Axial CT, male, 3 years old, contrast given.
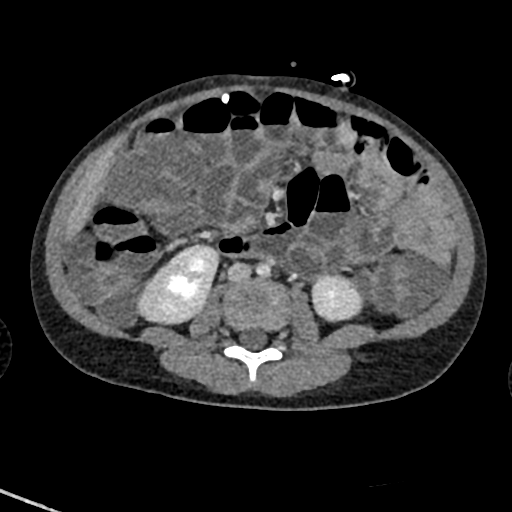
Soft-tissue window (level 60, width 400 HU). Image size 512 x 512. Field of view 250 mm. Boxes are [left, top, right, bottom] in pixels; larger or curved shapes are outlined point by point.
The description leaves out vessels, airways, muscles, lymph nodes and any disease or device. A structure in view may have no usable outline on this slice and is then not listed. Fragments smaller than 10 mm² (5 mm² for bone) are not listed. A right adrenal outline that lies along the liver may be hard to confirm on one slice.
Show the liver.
Outline 120,137 120,143 111,157 85,222 73,236 67,239 65,236 66,224 94,166 102,155.
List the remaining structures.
Large bowel: outline 237,89 254,94 260,101 260,109 257,113 238,114 231,119 227,155 204,171 190,193 191,202 201,212 201,223 186,233 166,235 147,219 148,231 157,243 158,255 143,278 135,302 135,322 123,327 104,320 73,293 63,257 64,243 73,239 86,225 112,160 132,144 143,124 172,115 204,97; outline 408,250 449,264 449,278 444,290 430,304 410,315 395,315 374,308 362,297 352,281 353,276 360,270 374,267 385,256
Right kidney: outline 194,246 209,247 218,258 202,306 187,319 175,323 161,323 145,317 138,308 139,297 144,287 169,261
Small bowel: outline 273,91 311,98 369,118 407,142 435,175 450,202 457,227 450,257 444,259 395,245 369,263 331,270 308,280 283,270 275,259 257,258 258,240 253,235 207,228 202,209 194,201 196,191 205,173 228,156 232,121 237,116 257,115 264,98
Duodenum: [216, 234, 256, 258]
Left kidney: [312, 275, 361, 320]
Bone: outline 231,346 238,346 253,353 257,353 269,348 274,348 278,350 281,355 277,359 269,359 262,362 256,368 254,378 251,378 248,367 242,360 236,357 231,357 225,353 225,350
Body surface (skin): [1, 326, 11, 371]; outline 218,74 291,76 343,86 410,126 436,148 457,173 481,223 487,254 487,279 479,318 469,340 457,358 434,381 396,399 341,409 266,411 218,407 109,383 75,367 48,340 32,299 30,252 38,218 58,177 85,144 136,104 177,84